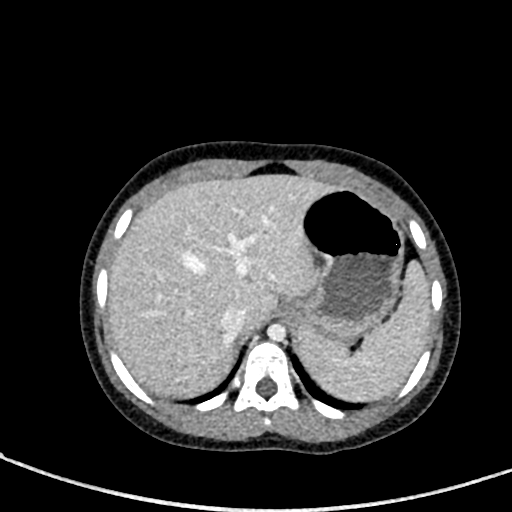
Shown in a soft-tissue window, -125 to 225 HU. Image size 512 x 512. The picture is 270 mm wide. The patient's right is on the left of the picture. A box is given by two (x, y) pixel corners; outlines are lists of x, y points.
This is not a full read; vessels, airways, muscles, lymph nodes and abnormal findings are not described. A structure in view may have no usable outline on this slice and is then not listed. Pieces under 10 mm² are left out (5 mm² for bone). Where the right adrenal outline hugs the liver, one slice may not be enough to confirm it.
Transverse CT slice, 4-year-old female, with contrast.
Anatomy:
Liver: outline (260, 175) (304, 178) (328, 183) (335, 188) (315, 198) (301, 216) (301, 229) (316, 264) (312, 287) (304, 293) (284, 298) (245, 333) (244, 309) (237, 306) (226, 311) (220, 319) (220, 327) (233, 342) (231, 361) (225, 375) (209, 389) (190, 397) (168, 397) (148, 391) (128, 369) (110, 325) (108, 282) (124, 237) (148, 205) (176, 188). The vertebral canal is at (256, 378)-(276, 396). The stomach is at outline (339, 188) (355, 192) (387, 213) (398, 224) (403, 239) (402, 270) (393, 303) (387, 314) (351, 345) (340, 343) (310, 325) (294, 326) (276, 319) (276, 311) (285, 300) (311, 293) (318, 284) (326, 260) (314, 251) (304, 231) (304, 215) (315, 200). Spleen: outline (412, 260) (425, 273) (431, 313) (425, 343) (409, 376) (395, 392) (370, 401) (349, 401) (329, 393) (309, 374) (293, 344) (301, 352) (321, 360) (344, 362) (357, 356) (362, 343) (393, 315) (400, 304) (407, 266). Left lung at outline (295, 360) (300, 365) (311, 382) (319, 390) (333, 400) (346, 405) (331, 405) (315, 397) (306, 388) (296, 370) (294, 363). The pancreas is at outline (300, 326) (308, 326) (323, 337) (345, 347) (349, 351) (349, 356) (346, 359) (328, 359) (316, 357) (305, 352) (300, 348) (298, 342) (298, 329). The bone is at (97, 270)-(107, 305); outline (112, 354) (116, 355) (119, 358) (133, 380) (150, 399) (151, 402) (147, 402) (141, 399) (125, 385) (114, 368) (112, 363); (114, 210)-(131, 237); (197, 394)-(225, 410); outline (263, 343) (275, 345) (285, 357) (291, 393) (297, 402) (297, 407) (294, 409) (287, 405) (281, 405) (273, 410) (259, 410) (254, 406) (248, 406) (238, 411) (234, 408) (245, 382) (244, 376) (248, 357) (256, 346) with a hole (267, 373) (278, 385) (277, 393) (268, 401) (255, 392) (256, 382); (314, 401)-(343, 418); outline (426, 352) (428, 352) (429, 355) (423, 373) (417, 382) (406, 393) (400, 395) (420, 358); (410, 221)-(425, 248); (431, 281)-(442, 309). Body surface (skin): outline (228, 140) (322, 144) (364, 154) (397, 172) (434, 217) (447, 242) (457, 273) (461, 309) (459, 339) (451, 368) (439, 393) (428, 408) (403, 429) (367, 445) (330, 455) (277, 450) (205, 451) (172, 445) (145, 433) (123, 416) (104, 393) (84, 347) (79, 314) (82, 267) (94, 230) (116, 194) (149, 161) (175, 148).